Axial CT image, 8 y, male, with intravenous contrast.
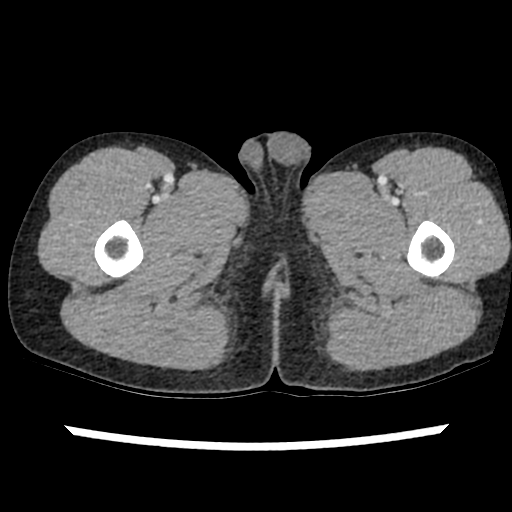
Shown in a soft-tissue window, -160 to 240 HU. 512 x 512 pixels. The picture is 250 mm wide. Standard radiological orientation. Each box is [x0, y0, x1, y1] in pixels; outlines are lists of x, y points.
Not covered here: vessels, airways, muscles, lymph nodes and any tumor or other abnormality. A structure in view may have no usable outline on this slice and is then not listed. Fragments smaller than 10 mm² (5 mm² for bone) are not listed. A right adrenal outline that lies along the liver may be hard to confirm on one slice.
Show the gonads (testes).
At [242, 141, 263, 170]; [269, 134, 305, 165]; about 3.5 cm² on this slice.
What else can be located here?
Skeleton: [94, 220, 143, 277]; [407, 221, 454, 276]
Outer skin contour: outline 276,131 299,136 318,162 364,140 405,132 453,136 471,144 488,158 510,210 511,272 510,301 495,342 486,355 426,381 375,391 317,391 271,382 233,393 171,394 104,381 44,359 24,346 14,330 8,309 10,258 18,230 39,184 66,150 98,134 140,132 179,140 233,168 250,139